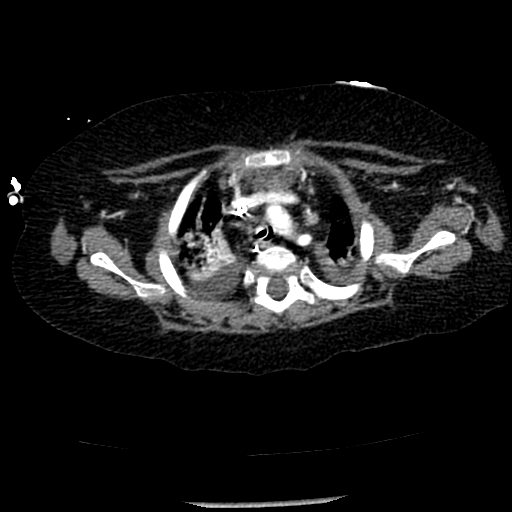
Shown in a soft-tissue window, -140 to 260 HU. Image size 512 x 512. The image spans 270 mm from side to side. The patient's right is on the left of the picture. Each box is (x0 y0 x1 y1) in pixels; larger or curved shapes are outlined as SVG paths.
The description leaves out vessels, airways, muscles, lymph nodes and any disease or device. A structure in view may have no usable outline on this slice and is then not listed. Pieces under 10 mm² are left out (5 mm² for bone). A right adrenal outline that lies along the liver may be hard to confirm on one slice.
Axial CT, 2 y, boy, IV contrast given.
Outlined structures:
- Right lung: outline M212 176H216L218 178L225 190V195L221 200L220 217L217 223L209 232L195 231L179 235L178 229L188 206L190 196Z
- Esophagus: (248 240 272 253)
- Spinal canal: outline M276 275L284 277L287 281V290L283 295L279 297L273 296L268 291L267 288V284L270 279Z
- Left lung: outline M337 191H340L343 194V200L347 207L352 235L345 253L339 257H334L332 256L328 246V236L331 226L330 203L333 194Z
- Skeleton: outline M98 252L104 253L124 275L136 282L159 285L163 288L164 291L153 299L141 297L135 289V285L123 276L105 267L92 263L90 258L93 254Z; outline M162 252L166 254L171 262L183 287V292L185 295L184 296L176 292L165 279L160 268L159 262V257Z; outline M200 174H202L201 179L193 188L177 227L175 231L171 233L169 231L168 224L176 202L186 186Z; (244 271 253 282); outline M274 150L287 151L289 153L290 158L289 161L287 163L269 164L262 165L259 167H251L248 165V155L255 152H271Z; outline M290 276H295L297 279V283L303 290L313 296L314 300L312 303H310L307 300L297 299L286 308L277 312L255 301V298L258 295V278L265 277L268 279L265 292L273 300L279 302L287 295L289 291V284L287 279Z; outline M271 247L283 248L291 253L295 259L282 269L278 270L268 268L258 261V257L261 252Z; outline M304 267H307L317 279L325 284L336 287H345L356 284L357 289L353 294L343 299H330L321 297L309 285L305 284L302 281L300 275Z; outline M363 223H367L370 225L373 235L372 251L369 257L365 260L360 248V233Z; outline M440 231H447L453 234L455 239L451 243L440 245L421 252L411 262L407 271L405 272H402L392 265L387 264L383 261L378 262L376 260L377 257L383 253L410 254L415 252L421 249L433 236Z
- Outer skin contour: outline M335 81L366 82L406 96L465 129L485 146L510 212V296L499 307L452 332L344 353L307 369L250 375L188 370L155 359L102 349L56 329L25 302L12 272L13 255L23 223L20 210L25 180L45 158L69 140L123 108L157 97L204 91L263 90Z